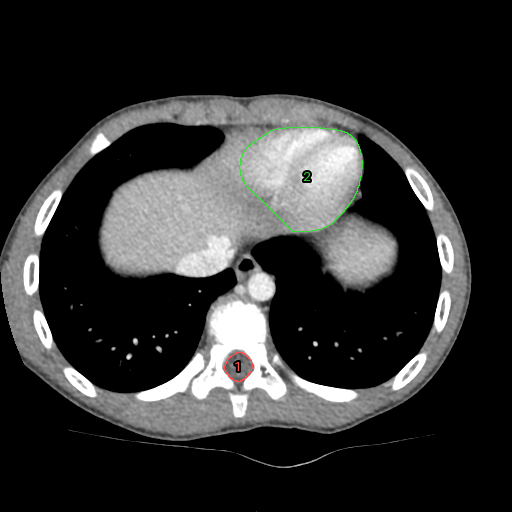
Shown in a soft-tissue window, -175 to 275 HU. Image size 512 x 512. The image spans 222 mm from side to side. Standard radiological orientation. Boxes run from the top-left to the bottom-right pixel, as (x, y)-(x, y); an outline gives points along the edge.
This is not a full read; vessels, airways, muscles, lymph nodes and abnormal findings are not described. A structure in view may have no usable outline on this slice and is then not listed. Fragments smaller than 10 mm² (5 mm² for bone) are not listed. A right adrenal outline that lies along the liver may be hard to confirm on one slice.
CT, axial slice, 5 y, boy, with intravenous contrast.
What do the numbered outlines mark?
1: spinal canal
2: heart
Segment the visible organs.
| Structure | Location |
|---|---|
| Right lung | outline (166, 122) (181, 126) (211, 126) (221, 131) (223, 138) (211, 152) (189, 167) (144, 171) (111, 191) (97, 229) (97, 246) (103, 264) (121, 278) (137, 279) (161, 274) (207, 278) (229, 268) (235, 275) (235, 284) (209, 304) (197, 346) (178, 373) (148, 389) (112, 391) (82, 374) (63, 355) (54, 340) (40, 299) (42, 239) (64, 193) (92, 158) (130, 130) |
| Liver | outline (237, 127) (265, 128) (241, 151) (238, 175) (242, 184) (282, 223) (287, 232) (236, 243) (225, 233) (210, 231) (204, 235) (206, 247) (186, 251) (167, 269) (131, 273) (111, 265) (102, 251) (101, 238) (115, 192) (127, 182) (152, 172) (183, 173) (201, 165) (218, 151) (227, 132); outline (351, 218) (364, 220) (382, 228) (390, 235) (395, 246) (395, 258) (390, 268) (376, 280) (359, 285) (346, 283) (338, 276) (328, 261) (320, 241) (321, 234) (327, 229) |
| Spinal canal | (224, 352)-(252, 381) |
| Esophagus | (235, 255)-(257, 278) |
| Heart | outline (286, 127) (341, 130) (350, 134) (359, 146) (362, 168) (357, 191) (344, 211) (321, 229) (292, 231) (245, 185) (240, 175) (240, 158) (245, 148) (270, 130) |
| Left lung | outline (360, 135) (375, 143) (397, 164) (425, 210) (435, 237) (441, 281) (433, 320) (419, 350) (394, 375) (376, 385) (335, 387) (301, 377) (276, 348) (269, 320) (270, 304) (276, 293) (276, 277) (262, 268) (252, 251) (256, 245) (277, 238) (302, 241) (318, 256) (321, 272) (328, 274) (344, 292) (363, 294) (394, 273) (400, 253) (397, 237) (387, 227) (355, 208) (362, 198) (364, 176) (364, 155) (358, 142) |
| Bones | (23, 255)-(38, 294); (33, 310)-(51, 348); outline (57, 190) (60, 192) (59, 201) (43, 232) (37, 234) (35, 232) (34, 226) (38, 212) (45, 200) (53, 192); (64, 368)-(95, 397); (90, 134)-(109, 153); outline (197, 354) (200, 354) (202, 356) (203, 367) (190, 379) (187, 387) (183, 391) (178, 391) (166, 398) (153, 401) (145, 401) (137, 397) (137, 395) (141, 392) (155, 388) (174, 378) (190, 363); outline (232, 302) (247, 308) (257, 308) (263, 315) (263, 344) (267, 361) (286, 388) (285, 393) (277, 399) (272, 398) (260, 387) (244, 388) (244, 381) (253, 371) (254, 365) (251, 358) (241, 349) (231, 350) (222, 362) (222, 369) (232, 381) (232, 387) (215, 386) (203, 398) (198, 398) (192, 393) (192, 382) (207, 367) (210, 351) (218, 342) (210, 331) (212, 315) (218, 307); (230, 394)-(247, 417); outline (294, 376) (307, 382) (322, 386) (351, 390) (356, 395) (349, 401) (330, 401) (301, 387) (295, 381); outline (422, 353) (425, 354) (426, 358) (421, 369) (404, 386) (398, 389) (394, 389) (392, 385) (398, 373) (413, 358); outline (409, 168) (417, 172) (428, 185) (433, 200) (433, 206) (431, 209) (428, 209) (423, 204) (413, 190) (406, 174) (406, 170); (435, 291)-(450, 331); (437, 234)-(454, 272) |
| Skin surface | outline (266, 94) (314, 98) (359, 114) (400, 143) (439, 186) (461, 228) (470, 268) (467, 307) (451, 348) (430, 379) (410, 397) (370, 419) (337, 432) (266, 427) (198, 440) (172, 441) (139, 435) (93, 415) (46, 383) (22, 357) (1, 304) (1, 240) (41, 181) (88, 131) (111, 114) (143, 102) (175, 96) |